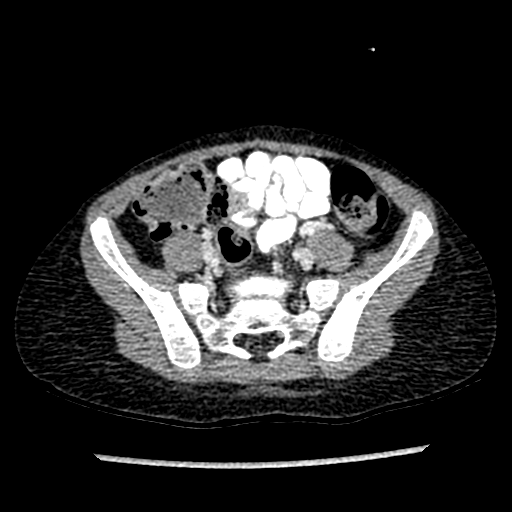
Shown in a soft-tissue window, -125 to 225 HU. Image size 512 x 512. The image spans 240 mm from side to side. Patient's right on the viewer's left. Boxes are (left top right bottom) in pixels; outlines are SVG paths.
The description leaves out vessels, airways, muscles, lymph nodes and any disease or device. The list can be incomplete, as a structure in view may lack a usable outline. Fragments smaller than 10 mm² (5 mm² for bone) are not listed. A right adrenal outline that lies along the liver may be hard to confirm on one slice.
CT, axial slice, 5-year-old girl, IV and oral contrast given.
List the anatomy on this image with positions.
- Large bowel: outline M186 159L201 161L227 181L239 224L253 237L251 256L235 270L226 268L208 230L194 225L165 241L155 242L130 210L138 188L166 168Z; outline M342 164L359 168L388 198L385 224L382 230L372 237L364 238L352 234L337 221L332 213L328 196L329 174L335 165Z
- Small bowel: outline M255 152L314 160L325 167L328 176L327 210L302 222L289 241L270 251L257 248L252 218L241 208L229 183L216 169L226 158Z
- Bone: outline M98 217L107 220L119 252L135 274L149 286L161 292H169L197 340L199 362L194 366L184 368L172 361L150 309L129 284L125 285L127 282L100 253L90 230V226Z; outline M185 283L206 287L208 295L205 311L219 319L229 314L241 300L270 299L276 301L291 317L308 310L315 312L319 318L318 326L311 331L305 344L287 349L273 358L268 354L285 340L283 332L277 329L236 333L231 342L249 354L248 358L218 351L207 345L196 323L201 312L194 314L184 308L178 289L179 284Z; outline M255 277H262L284 282L285 286L283 288V292L277 296L270 295L267 293H251L247 297L241 295L238 291H236L235 288L241 282Z; outline M318 279H330L336 280L338 282V289L335 298L331 302V304L319 310L310 306L311 302L306 288L311 281Z; outline M415 211L425 215L431 224L432 233L422 246L390 274L368 298L356 324L349 353L339 361L323 359L318 352L319 339L336 306L352 287L374 277L391 261L407 233Z
- Body surface (skin): outline M258 124L298 126L343 138L408 175L446 209L476 247L493 285L496 332L491 351L482 366L465 381L441 392L352 417L327 419L275 415L209 423L160 419L101 407L67 395L34 375L16 342L15 309L31 266L60 228L90 196L147 158L200 134Z